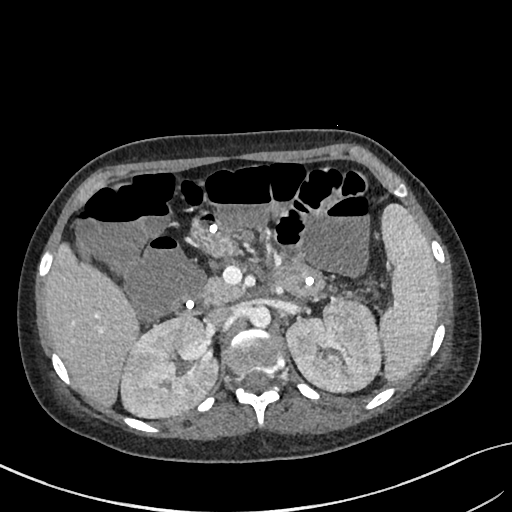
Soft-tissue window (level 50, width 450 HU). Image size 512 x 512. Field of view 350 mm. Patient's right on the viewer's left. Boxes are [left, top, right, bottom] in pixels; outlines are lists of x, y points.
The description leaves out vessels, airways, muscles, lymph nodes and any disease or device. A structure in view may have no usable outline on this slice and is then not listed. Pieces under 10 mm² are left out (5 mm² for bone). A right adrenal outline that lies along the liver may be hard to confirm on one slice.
CT, axial slice, girl, 15 years old, with contrast.
On this slice:
Liver: outline 64,241 82,262 93,265 117,286 131,305 138,323 139,335 124,359 115,400 108,407 96,403 75,385 50,333 45,307 46,284 58,248. The large intestine is at outline 164,171 176,175 174,198 169,204 171,219 165,233 173,236 186,256 206,274 206,281 202,291 184,297 172,315 140,322 124,285 114,271 103,262 81,259 72,239 78,212 96,189 127,182 134,174; outline 274,161 297,162 310,168 295,195 262,225 228,230 219,223 213,205 207,203 196,208 184,202 180,194 183,178 200,182 216,169; outline 356,195 366,195 369,199 369,255 365,273 361,277 350,278 310,264 303,255 301,240 306,225 313,216 338,199. Right kidney: outline 182,316 197,318 203,325 204,335 193,349 170,355 176,375 205,360 214,359 218,372 209,391 190,410 174,417 147,418 128,412 122,404 121,380 130,351 151,328. Duodenum: [175, 294, 209, 315]. Small intestine: [189, 209, 239, 257]; outline 326,166 337,166 343,171 349,168 358,171 366,178 368,189 363,193 331,200 305,222 299,241 300,252 310,266 321,271 325,284 316,296 303,299 272,284 266,277 269,268 283,263 274,243 272,218 299,192 313,167. Pancreas at [205, 275, 242, 304]. Spinal canal at [243, 371, 271, 392]. The left kidney is at outline 339,300 358,302 369,310 380,350 380,366 375,376 364,387 348,393 327,391 313,385 298,368 286,341 286,333 294,323 308,318 322,320 324,307. Spleen: outline 390,203 402,206 421,229 433,254 439,281 437,314 429,346 420,362 396,381 386,378 380,338 382,315 394,304 393,267 386,253 381,226 382,213. The skeleton is at [39, 253, 52, 275]; outline 54,354 60,359 67,373 69,380 68,383 65,382 58,375 54,368 52,362 52,356; outline 126,418 139,420 155,428 156,431 150,432 132,427 126,423; [198, 397, 213, 411]; outline 252,329 263,331 268,334 268,337 255,337 253,339 244,341 242,343 243,345 236,344 233,346 231,344 233,338 241,331; outline 238,388 241,388 245,392 252,393 256,396 260,396 265,391 277,388 276,391 279,396 276,400 268,403 265,406 263,411 263,421 261,423 258,421 254,407 249,403 242,403 238,399 236,394 236,390; outline 279,358 283,360 283,365 279,366 270,374 262,369 272,368 277,364; [298, 384, 319, 399]; outline 387,389 393,389 393,392 384,402 372,408 367,407 367,405 379,393; [394, 189, 405, 196]; outline 441,325 444,328 443,338 436,351 431,355 430,353 434,335 436,330; [431, 241, 444, 262]. Outer skin contour at outline 304,128 345,130 380,144 428,189 448,217 471,268 481,321 479,360 466,388 445,405 345,449 312,457 247,463 190,463 128,455 80,435 52,418 34,395 24,370 18,339 18,288 24,257 34,231 64,185 96,157 139,140 185,134.